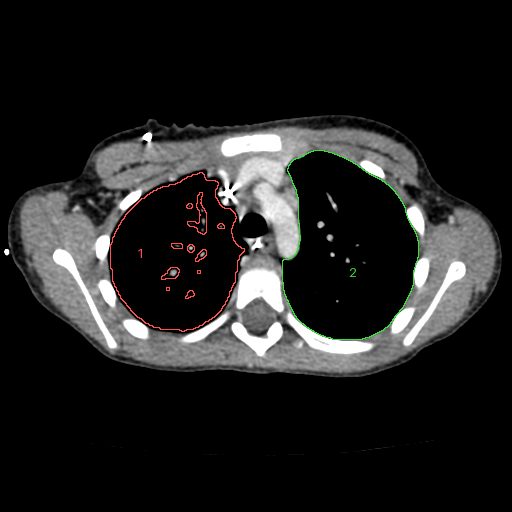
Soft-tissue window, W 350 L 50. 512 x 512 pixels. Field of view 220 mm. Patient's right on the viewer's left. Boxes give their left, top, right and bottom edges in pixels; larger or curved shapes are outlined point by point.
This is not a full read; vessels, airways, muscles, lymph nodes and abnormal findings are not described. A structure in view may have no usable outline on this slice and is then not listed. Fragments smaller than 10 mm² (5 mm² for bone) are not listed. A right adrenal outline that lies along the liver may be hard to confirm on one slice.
Axial CT image, female aged 4, with intravenous and oral contrast.
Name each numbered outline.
1: right lung
2: left lung
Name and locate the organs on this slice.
The right lung is at outline (199, 172) (207, 180) (218, 182) (215, 196) (223, 207) (235, 213) (231, 232) (244, 251) (237, 261) (235, 282) (229, 296) (214, 317) (193, 329) (160, 329) (137, 317) (120, 298) (112, 281) (110, 244) (125, 214) (141, 198) (157, 188) with a hole (200, 192) (200, 203) (206, 213) (206, 231) (203, 234) (187, 223) (199, 222) (196, 204). Spinal canal: left=243, top=299, right=271, bottom=331. The esophagus is at left=248, top=237, right=271, bottom=256. Left lung: outline (313, 150) (342, 156) (388, 184) (402, 201) (417, 236) (418, 257) (413, 285) (403, 307) (387, 327) (362, 339) (332, 339) (314, 332) (296, 318) (284, 294) (282, 260) (296, 252) (300, 239) (298, 198) (287, 168) (293, 159). Bones at outline (57, 249) (65, 250) (72, 257) (81, 281) (87, 290) (106, 329) (115, 342) (115, 347) (110, 347) (108, 345) (103, 332) (93, 316) (86, 300) (86, 297) (73, 275) (67, 268) (60, 265) (53, 259) (53, 253); left=95, top=235, right=109, bottom=259; left=98, top=280, right=115, bottom=306; left=119, top=190, right=140, bottom=209; left=123, top=319, right=147, bottom=338; outline (223, 315) (226, 316) (223, 322) (202, 338) (195, 341) (185, 341) (183, 339) (186, 336) (211, 324); left=221, top=134, right=281, bottom=156; outline (235, 322) (240, 323) (250, 336) (257, 338) (267, 338) (268, 330) (276, 322) (281, 326) (282, 332) (279, 338) (269, 346) (262, 355) (258, 355) (251, 347) (234, 333) (232, 325); left=237, top=270, right=283, bottom=311; outline (289, 314) (304, 327) (324, 338) (340, 341) (358, 341) (368, 343) (371, 346) (366, 350) (353, 353) (333, 353) (315, 348) (311, 346) (289, 322); left=361, top=160, right=383, bottom=177; left=392, top=308, right=413, bottom=333; outline (455, 261) (459, 261) (464, 265) (464, 274) (460, 278) (451, 282) (444, 290) (429, 317) (419, 329) (412, 341) (406, 345) (404, 343) (405, 337) (427, 311) (440, 289) (450, 265); left=407, top=207, right=423, bottom=233; left=414, top=258, right=428, bottom=286. The skin surface is at outline (312, 115) (360, 116) (396, 129) (414, 144) (435, 178) (450, 192) (481, 211) (497, 234) (501, 266) (487, 300) (453, 333) (397, 366) (362, 376) (326, 377) (237, 371) (178, 372) (123, 363) (100, 352) (46, 309) (34, 296) (8, 253) (6, 227) (20, 197) (33, 188) (74, 174) (94, 148) (113, 134) (149, 122) (227, 125).